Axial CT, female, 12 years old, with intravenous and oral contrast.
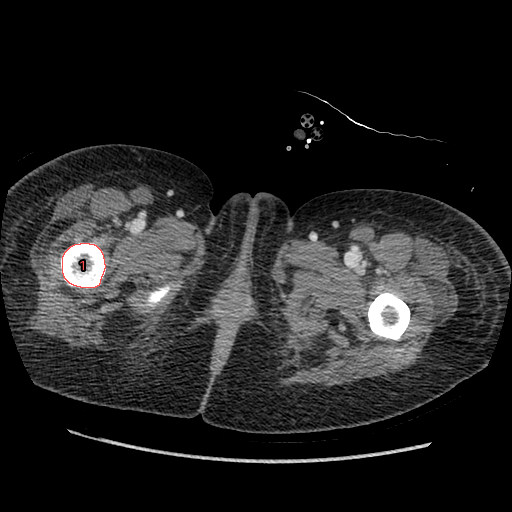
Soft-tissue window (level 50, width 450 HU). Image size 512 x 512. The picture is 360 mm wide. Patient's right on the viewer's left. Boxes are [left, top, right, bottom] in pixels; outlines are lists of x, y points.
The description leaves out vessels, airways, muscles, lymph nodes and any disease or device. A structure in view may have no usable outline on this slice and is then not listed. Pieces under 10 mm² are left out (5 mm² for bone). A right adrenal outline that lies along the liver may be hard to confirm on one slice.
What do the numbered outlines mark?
1: right proximal femur
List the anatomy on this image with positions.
Right proximal femur: outline 80,243 94,244 103,254 105,268 99,285 95,287 80,287 73,285 63,276 62,256 64,252 70,246
Other bones: [149, 287, 168, 302]; outline 386,292 398,297 409,308 410,311 410,321 403,333 397,339 380,336 374,333 369,325 370,323 367,312 370,304 381,293
Outer skin contour: outline 102,144 143,146 187,160 207,177 216,204 237,194 262,193 271,194 288,206 297,208 331,192 373,188 420,194 459,210 483,228 511,267 509,298 487,362 445,394 398,417 360,427 297,435 242,433 215,427 196,417 169,417 100,407 45,390 34,381 24,363 2,298 1,217 11,188 27,173 67,152